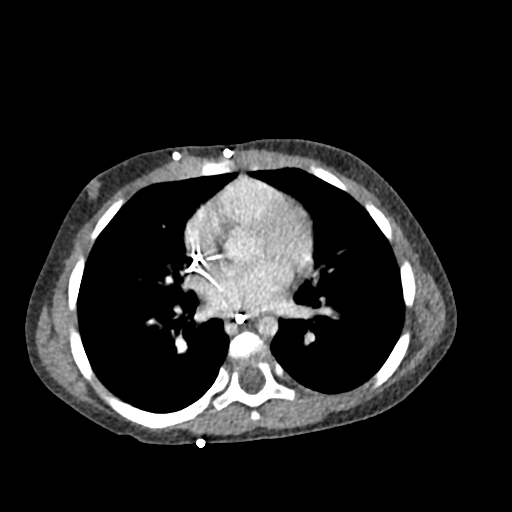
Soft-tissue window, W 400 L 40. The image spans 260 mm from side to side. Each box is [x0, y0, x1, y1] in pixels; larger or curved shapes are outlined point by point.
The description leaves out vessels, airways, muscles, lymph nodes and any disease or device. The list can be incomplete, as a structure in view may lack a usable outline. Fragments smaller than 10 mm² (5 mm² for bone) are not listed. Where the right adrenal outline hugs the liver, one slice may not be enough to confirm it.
Pediatric CT, axial slice, male, 3 years old, contrast given.
Structures:
Right lung at outline 220,174 232,174 233,177 201,203 185,224 182,239 188,262 180,274 181,286 194,293 197,299 192,320 196,324 210,319 222,322 228,338 226,356 212,384 195,401 164,413 141,409 121,399 102,383 84,349 77,302 86,261 100,233 141,189 161,182 with a hole 178,333 187,344 182,353 174,344; about 61.7 cm² on this slice. Heart at outline 239,173 293,198 306,210 312,223 309,272 286,302 269,316 259,317 246,308 239,308 224,317 205,305 189,280 192,260 185,247 186,223; about 36.0 cm² on this slice. Esophagus at [229, 309, 255, 331]; about 1.1 cm² on this slice. The spinal canal is at [238, 366, 265, 393]. Left lung: outline 286,168 302,170 350,196 385,237 399,270 403,300 399,335 380,367 365,381 345,391 326,393 304,385 280,364 270,347 281,320 309,320 314,323 319,317 341,319 340,312 328,303 324,294 317,298 315,305 299,303 295,299 305,286 317,289 322,275 330,274 334,268 317,261 314,256 316,212 310,210 301,197 255,175 263,170 with a hole 308,328 315,333 316,340 305,347 301,341; about 45.3 cm² on this slice. The skeleton is at outline 81,259 83,260 83,269 74,306 71,309 69,306 68,297 69,279 76,264; outline 72,332 75,332 79,336 91,371 89,378 87,378 81,372 74,359 70,340; outline 120,200 121,204 118,209 97,235 93,238 92,233 99,220 111,206; outline 221,368 227,374 227,381 223,388 212,394 207,405 194,417 172,425 167,425 164,427 149,427 135,422 117,411 108,399 112,398 139,410 153,414 168,414 177,412 200,399 216,381; [202, 161, 228, 174]; outline 260,363 267,364 270,373 277,384 293,391 293,398 288,399 270,397 258,405 253,406 236,399 231,401 224,407 217,409 214,405 214,402 228,389 231,383 232,375 235,372 237,373 237,379 240,388 247,394 256,394 264,387 266,378 259,366; [230, 332, 261, 357]; outline 313,167 315,169 319,168 333,175 344,185 345,188 344,189 334,185 318,176 313,171; [367, 205, 391, 237]; outline 406,334 408,336 408,342 401,360 392,373 380,384 377,384 377,374 386,362 400,338; [401, 263, 415, 304]. Outer skin contour: outline 277,138 319,142 353,154 394,189 417,220 447,276 456,311 453,339 432,371 400,402 360,421 287,437 202,445 154,444 134,439 98,425 57,397 42,382 30,361 26,345 26,314 32,290 54,238 83,188 108,168 146,152.